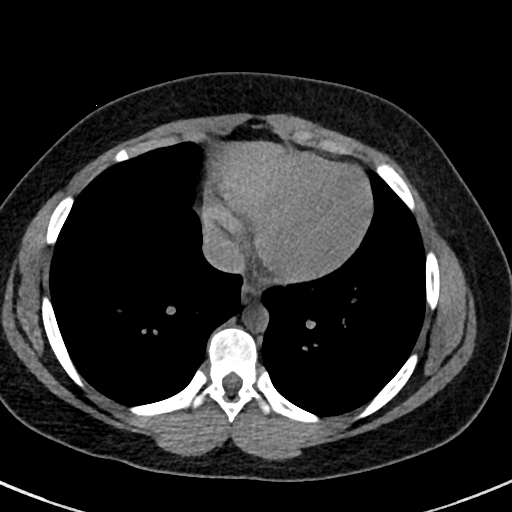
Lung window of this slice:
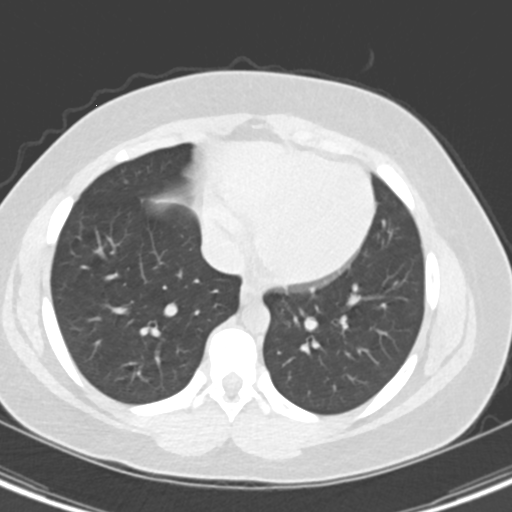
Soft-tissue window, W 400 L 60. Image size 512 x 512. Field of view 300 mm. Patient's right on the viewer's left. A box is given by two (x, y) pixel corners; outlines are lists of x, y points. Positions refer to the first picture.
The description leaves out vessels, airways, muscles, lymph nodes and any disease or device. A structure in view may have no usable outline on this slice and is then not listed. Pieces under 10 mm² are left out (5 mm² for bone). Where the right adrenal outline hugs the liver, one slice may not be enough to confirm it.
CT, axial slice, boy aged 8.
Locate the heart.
Outline (291, 149) (312, 152) (327, 161) (357, 165) (369, 183) (373, 207) (360, 243) (343, 263) (317, 277) (288, 283) (273, 278) (258, 253) (246, 242) (222, 231) (206, 231) (203, 203) (207, 182) (227, 201) (238, 206) (254, 208) (270, 203) (288, 183) (292, 167).
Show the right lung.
Outline (183, 142) (196, 147) (196, 167) (191, 176) (193, 198) (189, 207) (201, 230) (201, 253) (216, 270) (241, 277) (239, 310) (209, 334) (203, 358) (181, 390) (158, 401) (129, 405) (91, 385) (72, 360) (60, 332) (50, 294) (52, 257) (74, 203) (97, 176) (121, 162) with a hole (166, 197) (174, 197) (178, 201) (156, 201) with a hole (170, 303) (176, 307) (172, 316) (165, 313) (165, 307).
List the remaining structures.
- Spinal canal: outline (230, 372) (237, 374) (242, 382) (239, 389) (233, 395) (229, 395) (222, 384) (223, 378)
- Left lung: outline (372, 173) (407, 207) (417, 225) (425, 259) (423, 320) (403, 364) (370, 399) (336, 415) (319, 415) (287, 399) (270, 378) (262, 357) (270, 312) (262, 296) (271, 288) (287, 288) (291, 284) (319, 280) (340, 269) (356, 253) (376, 210) (370, 182) with a hole (308, 317) (317, 324) (312, 330) (303, 323)
- Esophagus: (241, 284)-(257, 303)
- Liver: outline (227, 143) (270, 143) (288, 151) (287, 176) (276, 195) (261, 203) (243, 204) (234, 201) (219, 190) (211, 174) (211, 156) (217, 147)
- Bones: outline (44, 299) (46, 299) (51, 306) (67, 355) (81, 384) (77, 383) (65, 370) (50, 344) (42, 315) (42, 305); outline (66, 198) (70, 198) (72, 200) (69, 211) (55, 240) (52, 242) (48, 242) (47, 229) (50, 218) (57, 206); (116, 150)-(127, 160); outline (231, 328) (245, 332) (253, 341) (256, 355) (255, 381) (251, 386) (269, 406) (267, 413) (252, 397) (230, 421) (226, 412) (209, 394) (203, 397) (199, 405) (195, 405) (192, 398) (183, 407) (159, 414) (139, 415) (132, 411) (135, 407) (176, 395) (191, 382) (198, 371) (205, 377) (205, 381) (195, 393) (196, 396) (200, 395) (212, 383) (209, 351) (212, 338) (219, 332) with a hole (230, 371) (234, 371) (243, 380) (238, 392) (240, 399) (235, 403) (228, 403) (221, 397) (224, 393) (221, 380); outline (264, 372) (267, 373) (271, 384) (282, 397) (295, 406) (315, 416) (316, 420) (309, 422) (295, 420) (274, 410) (268, 399) (258, 386) (258, 380); outline (412, 356) (416, 357) (416, 361) (412, 372) (405, 383) (383, 405) (371, 413) (362, 416) (361, 414); outline (383, 165) (391, 168) (407, 186) (413, 200) (412, 207) (410, 207) (379, 174) (377, 170) (380, 166); outline (429, 254) (432, 254) (436, 259) (439, 272) (439, 293) (437, 301) (433, 307) (427, 299) (426, 291) (426, 261)
- Skin surface: outline (210, 72) (301, 76) (352, 86) (380, 96) (406, 111) (428, 131) (476, 199) (510, 260) (510, 352) (484, 406) (464, 430) (445, 444) (399, 463) (332, 479) (275, 482) (190, 477) (145, 471) (81, 453) (33, 431) (1, 406) (1, 200) (61, 136) (97, 108) (148, 86)